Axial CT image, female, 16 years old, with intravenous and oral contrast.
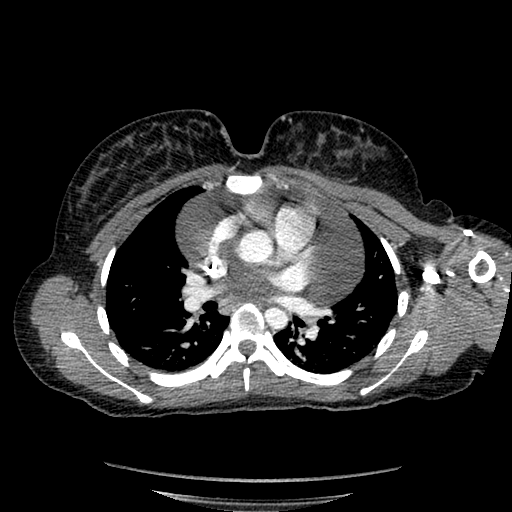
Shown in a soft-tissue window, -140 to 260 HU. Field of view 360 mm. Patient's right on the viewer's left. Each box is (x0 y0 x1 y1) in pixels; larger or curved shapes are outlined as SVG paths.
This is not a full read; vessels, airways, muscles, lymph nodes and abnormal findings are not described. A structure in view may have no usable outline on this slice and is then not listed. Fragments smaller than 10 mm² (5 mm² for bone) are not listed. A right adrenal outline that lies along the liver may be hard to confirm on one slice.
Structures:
- Right breast: outline M182 109L205 110L217 116L229 136L233 159L196 167L149 187L124 204L82 251L76 254L64 252L56 238L58 217L68 186L86 156L107 136L134 121Z
- Right lung: outline M193 186L199 190L179 207L172 224L173 240L184 260V264L179 266V273L185 279L178 290L177 301L187 315L182 318L184 323L178 329L166 327L161 331L183 335L195 326L202 332H208L211 322L202 319L207 312L204 308L207 302L215 303V311L226 318L227 323L219 342L205 356L188 361L182 354L171 360L175 350L172 348L161 362L148 364L124 348L108 319L110 268L119 249L160 203L175 192Z with a hole M184 340H195L198 344L183 350L178 344Z with a hole M141 345H150L153 349L146 352L139 347Z
- Heart: outline M263 196H285L304 202L313 207L322 220V252L318 270L303 290L292 295L262 297L240 291L222 278L212 261L211 241L217 224L236 207Z
- Esophagus: (220 301 235 314)
- Spinal canal: (238 339 255 355)
- Left breast: outline M302 110L356 118L388 135L414 167L419 202L407 207L383 191L344 183L264 158L260 150L272 122L283 114Z
- Left lung: outline M359 221L377 236L389 259L397 289L396 312L369 354L330 373L308 371L282 352L274 336L290 328L297 331L300 344L313 340L318 334V321L330 315L332 307L360 280L364 270V249L357 227Z
- Skeleton: outline M64 331L73 332L78 337L81 344L91 358L103 370L131 388L148 396L151 398V401H140L131 390L116 381L111 380L103 374L90 362L81 350L77 348H71L66 345L61 339V334Z; (97 307 108 333); outline M113 248L115 249V251L108 269L105 283L102 285L100 276L103 263L108 253Z; outline M110 342L114 343L126 355L128 363L126 366L121 364L112 354L109 349Z; outline M238 312L240 315L235 323L239 327L250 332L255 325L262 332L268 331L276 347L299 368L315 374H333L344 370H349L350 374L335 385L306 382L285 373L277 375L262 359L248 362V358L255 351L256 343L245 339L238 344V350L245 360L230 363L216 378L208 374L195 382L171 387L161 386L151 379L152 373L180 374L199 367L216 350L224 333L231 330L232 316Z; (226 175 261 194); (243 368 250 390); outline M250 304L260 313L263 323L260 322L256 313L249 306Z; outline M420 330H425L428 333V338L423 347L418 351L412 352L408 355L387 379L368 392L362 394L360 391L363 388H367L375 384L385 377L396 366L407 351L411 343L410 340Z; outline M392 329L395 330V335L392 342L381 355L376 357L378 344L382 338Z; outline M382 238L390 245L397 258L400 267L399 273L395 271L392 265L390 258L381 241Z; (398 291 408 316); (468 249 496 283)
- Outer skin contour: outline M183 109H199L213 114L225 127L233 144L243 152L255 151L272 123L289 112L319 110L357 118L381 130L402 148L426 197L442 202L459 214L487 220L510 233V296L491 354L477 376L462 390L445 397H410L366 409L331 411L298 407L159 417L109 415L43 383L28 367L16 343L14 309L24 282L50 252L60 205L72 176L88 153L117 129L145 116Z